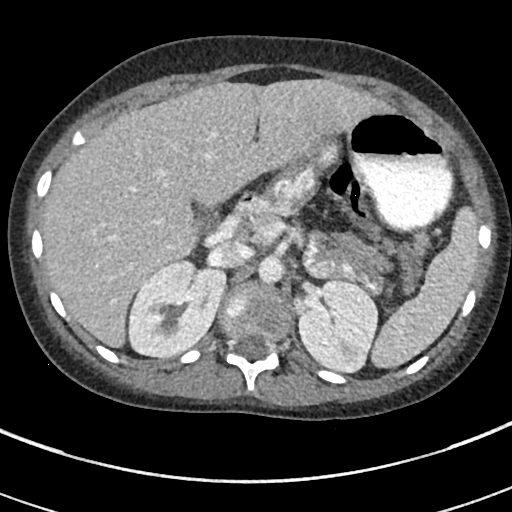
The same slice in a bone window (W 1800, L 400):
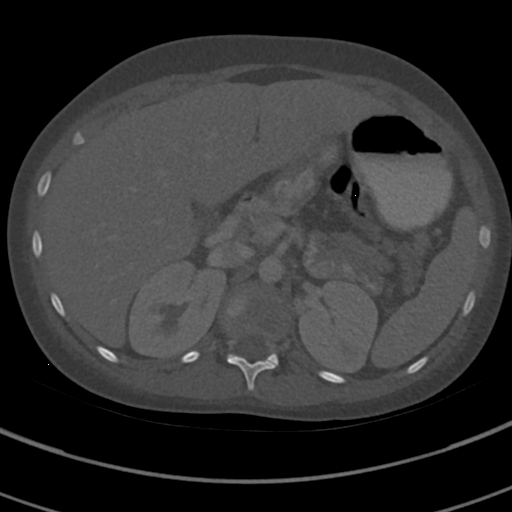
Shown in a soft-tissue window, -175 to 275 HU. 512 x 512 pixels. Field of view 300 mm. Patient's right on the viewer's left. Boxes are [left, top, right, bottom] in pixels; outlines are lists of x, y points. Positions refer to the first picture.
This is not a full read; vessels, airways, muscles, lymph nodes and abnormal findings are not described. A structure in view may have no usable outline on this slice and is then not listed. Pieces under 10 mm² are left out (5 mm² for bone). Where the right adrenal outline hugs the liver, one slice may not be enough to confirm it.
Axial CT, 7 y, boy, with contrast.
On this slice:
The spinal canal is at outline 245,333 258,333 265,337 267,348 263,356 256,359 251,359 243,357 238,353 236,350 236,340 240,335. Liver: outline 301,79 331,80 394,107 361,113 341,129 258,175 218,205 191,197 188,210 197,240 192,250 160,264 136,288 125,313 124,343 120,348 111,347 95,337 65,305 50,276 44,252 44,203 63,161 119,116 200,86 218,82 267,85. Gallbladder: outline 192,200 197,200 203,204 212,206 217,209 219,214 219,222 216,228 211,233 206,235 200,235 196,231 194,227 192,209 190,205. Spleen: outline 464,207 475,213 477,248 471,278 457,311 443,332 415,357 397,367 376,366 369,356 379,331 399,306 420,291 430,260 447,246 454,219. Stomach at outline 375,112 398,112 410,117 433,134 447,150 455,188 447,209 439,219 412,233 384,227 348,151 325,174 314,195 293,214 281,215 270,206 263,192 276,172 314,144 341,136 358,119. Pancreas at outline 262,212 276,214 281,216 284,220 281,223 271,222 267,224 262,229 262,231 264,235 268,238 269,242 264,247 260,249 255,249 242,241 240,238 240,229 244,221 249,216. Duodenum at outline 244,189 252,190 258,193 270,210 259,210 247,214 242,220 235,237 210,248 205,248 203,241 218,229. The small intestine is at outline 315,229 333,233 353,231 389,257 394,263 395,272 392,292 387,296 375,297 359,283 344,277 312,277 304,268 301,257 306,246 307,233; outline 423,231 429,233 431,237 431,246 425,261 422,263 412,243 412,235. The large intestine is at outline 346,157 361,183 378,226 390,238 409,243 418,258 420,277 414,291 409,295 402,293 397,260 360,232 324,192 324,185 329,174. The right kidney is at outline 178,260 185,260 201,269 218,268 226,275 213,320 195,342 173,357 137,353 127,336 134,296 156,270. Left kidney at outline 332,280 359,286 372,299 378,311 365,361 353,373 343,373 319,365 299,336 293,299 296,297 308,308 329,314 331,311 322,296 322,288. Bones at [32, 232, 41, 256]; [38, 172, 51, 195]; [51, 294, 64, 315]; [74, 133, 83, 144]; [97, 346, 116, 361]; [182, 350, 198, 362]; outline 272,353 275,354 277,357 277,364 271,369 264,369 260,371 256,375 253,381 253,387 251,389 248,387 246,378 242,370 238,366 228,362 227,360 228,356 230,354 233,354 244,358 250,363 254,363 259,360 265,359; [228, 300, 242, 315]; [319, 371, 343, 383]; [407, 357, 426, 373]; [463, 292, 474, 314]; [479, 226, 489, 247]. Skin surface: outline 231,34 342,40 396,56 426,74 454,101 487,150 510,201 510,279 495,321 480,350 455,379 433,395 394,411 336,421 147,409 108,399 73,381 47,357 30,331 12,280 7,227 14,183 37,137 78,94 129,57 175,40.